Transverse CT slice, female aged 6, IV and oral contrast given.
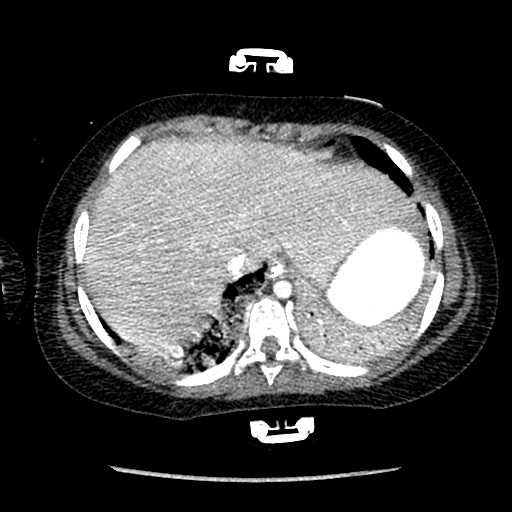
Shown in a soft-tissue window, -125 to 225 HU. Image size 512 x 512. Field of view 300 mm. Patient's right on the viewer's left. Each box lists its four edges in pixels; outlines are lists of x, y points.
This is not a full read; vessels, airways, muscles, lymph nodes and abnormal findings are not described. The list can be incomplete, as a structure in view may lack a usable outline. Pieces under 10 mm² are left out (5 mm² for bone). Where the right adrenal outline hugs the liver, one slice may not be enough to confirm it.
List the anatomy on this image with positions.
The spinal canal is at left=261, top=336, right=279, bottom=353. The right lung is at left=225, top=287, right=235, bottom=296. Left lung: outline (354, 136) (361, 136) (366, 138) (382, 150) (405, 175) (409, 181) (410, 187) (406, 191) (404, 190) (387, 174) (364, 161) (356, 152) (351, 143) (351, 138); 4.0 cm². The heart is at left=307, top=139, right=350, bottom=162; 2.8 cm². Esophagus: left=265, top=263, right=284, bottom=281; 1.1 cm². Liver: outline (164, 141) (263, 142) (289, 148) (325, 165) (368, 166) (411, 200) (423, 219) (427, 240) (422, 243) (411, 230) (399, 223) (376, 225) (348, 249) (321, 286) (313, 283) (285, 257) (270, 255) (234, 276) (224, 286) (205, 324) (188, 340) (166, 348) (150, 348) (132, 342) (106, 322) (88, 294) (85, 282) (88, 237) (96, 206) (110, 180) (142, 148); 146.2 cm². Stomach: outline (392, 226) (406, 231) (418, 242) (423, 254) (421, 284) (414, 296) (396, 313) (363, 326) (337, 309) (327, 298) (326, 291) (340, 265) (362, 240) (378, 229); 23.3 cm². Bones at left=74, top=212, right=89, bottom=260; outline (79, 288) (83, 291) (90, 302) (101, 326) (110, 338) (109, 340) (112, 347) (109, 347) (99, 338) (86, 318) (78, 298); outline (132, 136) (139, 140) (138, 145) (113, 170) (111, 170) (110, 163) (114, 155) (120, 147); outline (241, 342) (243, 343) (243, 346) (237, 352) (234, 358) (234, 362) (229, 371) (225, 375) (205, 384) (187, 386) (182, 385) (180, 383) (188, 376) (204, 372) (220, 364) (240, 346); outline (264, 298) (273, 301) (285, 316) (289, 328) (289, 346) (297, 353) (297, 357) (294, 359) (277, 359) (276, 353) (281, 347) (278, 339) (274, 335) (266, 335) (262, 338) (259, 346) (265, 358) (262, 361) (252, 361) (236, 373) (236, 365) (250, 346) (249, 328) (251, 310); left=262, top=366, right=280, bottom=383; outline (296, 336) (308, 350) (320, 358) (338, 364) (348, 364) (351, 366) (361, 367) (364, 369) (364, 372) (355, 376) (338, 376) (313, 369) (304, 356) (294, 346) (294, 339); outline (386, 145) (397, 151) (408, 163) (411, 169) (408, 173) (399, 167) (390, 157) (385, 147); outline (438, 274) (440, 274) (443, 277) (443, 288) (439, 303) (430, 322) (422, 331) (420, 331) (424, 310) (428, 302) (429, 295) (432, 291) (432, 288) (437, 280); outline (427, 205) (431, 206) (435, 210) (441, 224) (443, 240) (439, 247) (432, 235) (427, 222). The skin surface is at left=1, top=239, right=25, bottom=318; outline (185, 93) (360, 97) (399, 114) (429, 135) (456, 163) (471, 186) (495, 249) (497, 308) (489, 335) (473, 361) (433, 393) (386, 409) (308, 404) (268, 411) (257, 408) (184, 421) (104, 405) (82, 396) (64, 383) (46, 361) (34, 328) (35, 266) (41, 251) (37, 234) (48, 199) (72, 159) (105, 124) (142, 102).